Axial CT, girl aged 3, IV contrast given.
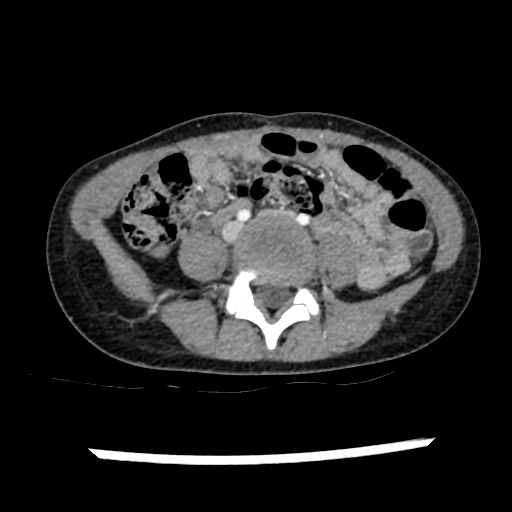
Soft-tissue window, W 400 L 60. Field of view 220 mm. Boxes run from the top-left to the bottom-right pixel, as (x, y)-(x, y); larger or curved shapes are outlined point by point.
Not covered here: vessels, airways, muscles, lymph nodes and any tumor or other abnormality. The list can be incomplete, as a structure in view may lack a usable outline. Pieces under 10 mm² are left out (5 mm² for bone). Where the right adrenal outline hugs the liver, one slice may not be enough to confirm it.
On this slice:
- Large bowel: outline (174, 151) (183, 151) (187, 155) (194, 186) (180, 205) (182, 215) (178, 223) (177, 240) (166, 257) (157, 258) (129, 246) (121, 229) (120, 205) (132, 183) (155, 162); outline (269, 158) (281, 160) (324, 182) (325, 210) (321, 215) (311, 217) (297, 213) (275, 194) (262, 201) (236, 197) (235, 185) (238, 182) (250, 180) (262, 163)
- Small bowel: outline (272, 130) (311, 138) (327, 148) (348, 143) (364, 144) (399, 168) (426, 207) (432, 231) (427, 251) (412, 255) (408, 269) (383, 285) (369, 290) (361, 288) (352, 240) (338, 231) (317, 239) (312, 233) (311, 223) (330, 209) (350, 217) (348, 208) (362, 206) (365, 199) (329, 167) (313, 167) (273, 155) (257, 161) (239, 156) (226, 159) (224, 162) (231, 172) (231, 179) (219, 185) (223, 192) (222, 200) (214, 207) (202, 207) (189, 213) (183, 211) (183, 203) (196, 186) (190, 148) (224, 144); outline (235, 200) (246, 200) (252, 206) (250, 208) (239, 209) (231, 218) (222, 225) (219, 227) (213, 227) (209, 221) (210, 217) (214, 213); (325, 185)-(334, 203)
- Bone: outline (242, 271) (253, 271) (255, 273) (255, 277) (248, 282) (248, 286) (254, 305) (269, 324) (277, 322) (284, 312) (294, 304) (293, 299) (301, 289) (305, 289) (311, 294) (318, 306) (317, 313) (311, 313) (307, 320) (295, 321) (284, 328) (277, 337) (275, 346) (270, 349) (266, 344) (264, 333) (256, 323) (248, 319) (237, 318) (226, 307) (229, 289)
- Body surface (skin): outline (224, 112) (265, 115) (323, 112) (344, 116) (394, 136) (443, 169) (469, 201) (480, 240) (477, 280) (456, 321) (434, 341) (402, 357) (305, 375) (217, 375) (150, 369) (118, 360) (89, 342) (62, 310) (48, 272) (48, 225) (60, 190) (80, 167) (99, 156) (186, 120)